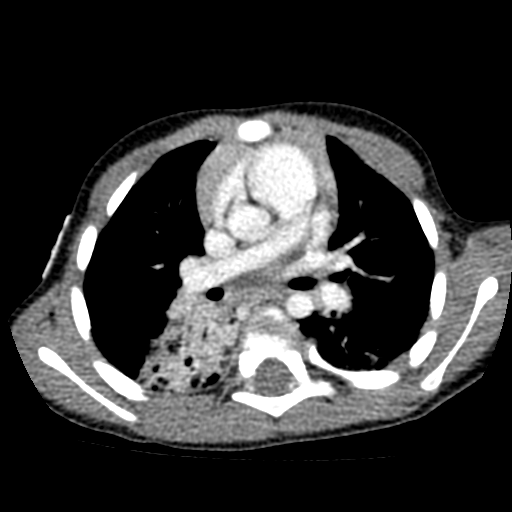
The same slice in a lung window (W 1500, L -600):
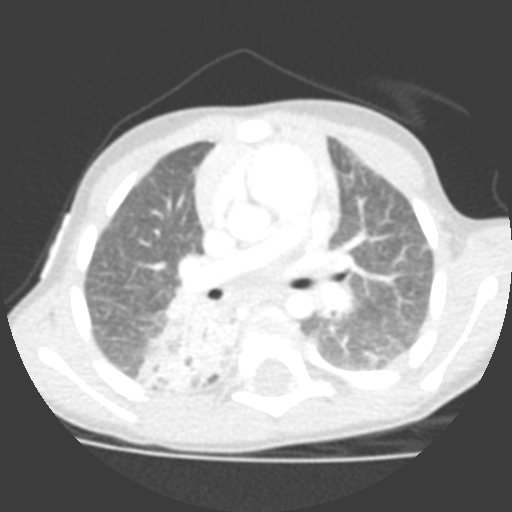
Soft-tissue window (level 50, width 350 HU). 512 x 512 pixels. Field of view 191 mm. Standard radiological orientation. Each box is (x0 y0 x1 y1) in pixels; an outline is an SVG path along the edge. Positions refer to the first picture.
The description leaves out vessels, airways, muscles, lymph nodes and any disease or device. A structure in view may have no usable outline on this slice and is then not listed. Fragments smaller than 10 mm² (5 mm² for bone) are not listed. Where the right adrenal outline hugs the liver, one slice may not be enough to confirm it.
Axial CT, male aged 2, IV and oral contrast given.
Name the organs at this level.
Spinal canal, right lung, left lung, heart, thymus and esophagus.
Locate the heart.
Outline M271 142L297 145L315 168L333 214V227L325 254L311 268L298 274L229 277L216 269L204 246L206 232L212 223L216 185L244 153Z.
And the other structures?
- Spinal canal: (254 358 291 395)
- Right lung: outline M195 142L212 144L193 171L195 211L202 230L201 251L186 253L177 262V284L173 295L165 308L151 318L153 324L144 335L142 361L133 372L128 366L112 361L96 340L86 299V274L101 234L130 191L161 158Z
- Left lung: (302 317 319 332); (323 337 339 354); outline M332 139L405 197L431 251L433 267L427 308L408 345L392 340L385 346L375 344L354 355L347 345L349 337L337 331L338 324L356 306L351 283L354 274L365 280L386 283L394 277L370 273L355 262L351 250L365 240L377 238L370 237L363 228L340 245L333 246L330 242L341 215L338 179L328 151V143Z
- Thymus: outline M227 141L242 142L248 144L250 147H246L242 150L216 180L211 192L209 203L210 221L206 226H204L200 218L197 201L198 173L200 167L210 153L220 143Z; outline M287 129L307 130L324 134L325 151L336 189L335 205L329 199L320 180L316 164L308 153L293 141L280 140L272 137L275 133Z
- Esophagus: (245 285 291 305)
- Bones: outline M41 347L48 348L57 354L85 384L118 407L132 414L135 417V419L127 420L121 417L85 391L68 376L44 362L40 358L38 353V350Z; (71 287 89 339); (77 226 96 269); outline M96 361H100L111 366L137 384L142 390L141 393L145 399H131L116 391L99 374L94 366V362Z; (107 173 135 214); outline M250 333L288 338L293 343V349L300 355L309 380L315 384L327 383L331 392L308 396L277 416L235 400L232 396L238 392L264 397H278L291 393L300 385L287 365L275 356L265 357L250 376L244 377L241 374L239 356L242 349L240 346Z; (238 120 269 140); outline M311 346L314 347L317 354L323 361L338 370L348 372L388 370L396 373L398 378L394 382L382 388L366 389L358 387L351 380L339 373H336L312 362L309 357V349Z; (410 331 436 366); (414 200 437 247); outline M489 277H493L497 281L496 292L483 304L479 310L465 339L446 365L439 383L432 389L423 388L421 386L422 382L448 356L461 338L470 321L479 287L482 282Z; (430 272 446 319)
- Skin surface: outline M301 100L348 104L390 120L421 146L443 192L460 212L473 218L510 223L511 279L507 303L510 310L477 378L429 413L400 425L248 452L191 451L135 443L92 431L60 415L42 396L22 359L13 332V319L17 308L38 281L58 232L94 163L130 131L168 114Z